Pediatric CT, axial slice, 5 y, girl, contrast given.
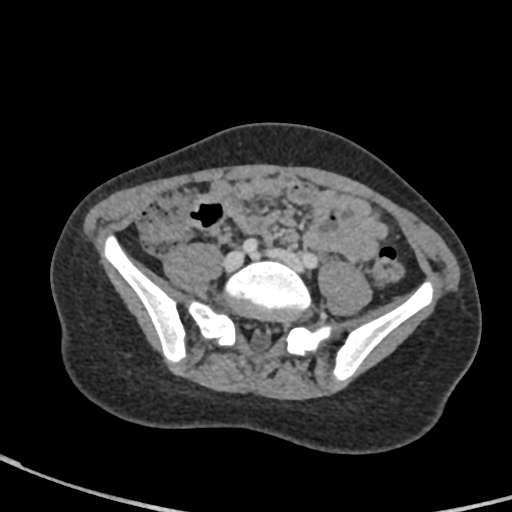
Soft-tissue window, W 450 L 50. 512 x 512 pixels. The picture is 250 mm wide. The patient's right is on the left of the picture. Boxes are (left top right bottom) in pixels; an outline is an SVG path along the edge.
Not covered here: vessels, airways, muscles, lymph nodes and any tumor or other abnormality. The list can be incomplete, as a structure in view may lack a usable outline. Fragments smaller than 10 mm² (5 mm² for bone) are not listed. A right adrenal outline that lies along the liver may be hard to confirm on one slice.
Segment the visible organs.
[{"structure": "large bowel", "location": ["outline M178 187L186 189L191 195L187 224L194 234L166 257H157L141 247L134 222L135 217L149 199L161 196Z", "(371 245 405 288)"]},
{"structure": "small bowel", "location": ["outline M284 173L294 174L319 189H331L361 198L377 208L379 219L387 225L388 233L379 241L375 254L369 259L352 261L339 253L307 247L304 233L314 220L315 210L309 204L298 205L290 201L285 188L276 196L259 193L245 201L243 211L247 215L261 216L275 209L280 211L279 217L263 234L243 233L231 217L210 229L189 224L194 200L206 193L214 181L233 184L256 178H274Z"]},
{"structure": "bone", "location": ["outline M111 236L130 262L174 301L184 331L185 355L179 360L172 361L164 354L160 337L144 303L106 257L105 243Z", "outline M193 302H197L208 307L217 315L226 316L232 322L235 334V339L232 344L223 345L219 343L218 337H206L203 335L200 326L189 310Z", "outline M257 262H277L292 270L307 290L309 304L304 308L296 306L268 308L253 302L249 298L232 295L227 291L226 287L232 276Z", "(287 327 329 354)", "outline M427 282L432 289L429 303L387 333L370 350L351 375L345 379H338L334 374L336 358L348 336L359 327L403 304Z"]},
{"structure": "body surface (skin)", "location": ["outline M259 122L295 123L320 128L368 150L435 208L467 253L481 311L477 350L437 422L423 436L407 445L373 454H335L246 429L148 427L116 417L95 405L77 389L66 372L61 356L50 268L58 238L77 205L96 187L122 172L221 130Z"]}]